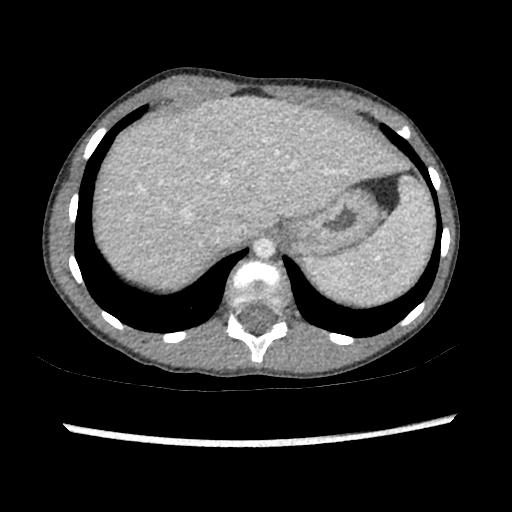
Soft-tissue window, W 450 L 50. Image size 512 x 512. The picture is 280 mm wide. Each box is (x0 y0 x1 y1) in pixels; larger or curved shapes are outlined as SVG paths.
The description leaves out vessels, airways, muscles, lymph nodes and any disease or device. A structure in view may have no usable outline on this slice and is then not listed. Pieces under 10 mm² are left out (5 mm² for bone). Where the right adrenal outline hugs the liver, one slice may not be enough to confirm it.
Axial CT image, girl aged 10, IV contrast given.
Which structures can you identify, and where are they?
- Spinal canal: outline M255 301H260L270 305L276 312V318L273 324L268 329L260 332H255L247 329L242 324L239 318V314L242 309L248 304Z
- Right lung: outline M142 107L144 111L113 136L93 180L89 214L91 237L109 273L120 284L138 292L158 297L171 296L189 288L221 260L244 252L227 274L215 310L204 321L176 331L139 329L109 313L88 290L76 259V217L86 165L102 139L123 118Z; 23.7 cm²
- Left lung: outline M438 231L439 258L435 276L425 296L384 331L360 337L347 335L319 327L300 312L284 264L285 259H289L299 269L307 283L320 296L336 306L350 310H371L401 298L420 281L437 244Z; outline M383 126L392 130L411 147V149L417 155V157L426 169V178L418 168V166L383 131Z; 14.1 cm²
- Liver: outline M232 97L277 100L335 117L385 144L401 156L408 167L395 173L350 181L315 211L277 219L273 226L227 248L177 289H154L128 277L105 258L92 228L98 177L116 138L140 120Z; 109.0 cm²
- Spleen: outline M403 174L424 185L434 215L433 242L418 276L402 293L377 304L353 305L326 295L310 276L302 258L330 256L361 244L397 206L398 178Z; 25.8 cm²
- Stomach: outline M351 187L365 190L381 210L379 222L362 241L326 255H302L284 241L282 229L287 223L317 212Z; 12.8 cm²
- Bones: (68 195 77 221); (69 256 81 282); (84 128 105 157); (102 312 122 329); (164 332 185 343); outline M230 316L234 317L245 332L251 334L256 338L269 332L275 324L280 322L285 323L287 330L283 336L276 338L271 342L266 348L260 361H253L251 357L252 353L248 346L242 340L231 337L228 334L226 330Z; outline M256 261L273 266L277 270L279 274V279L276 285L269 290V286L263 280L255 279L243 289L236 287L234 285V276L237 271L244 264Z; (234 296 250 303); (330 333 352 345); (398 126 409 137); (402 303 423 325); (429 168 440 189); (441 228 450 255)
- Skin surface: outline M174 68H206L262 78H317L345 82L379 96L409 118L447 175L458 224L457 251L447 287L436 310L414 334L377 359L330 377H215L167 371L136 361L97 338L77 319L53 287L44 264L43 224L52 188L74 146L111 104L144 80Z